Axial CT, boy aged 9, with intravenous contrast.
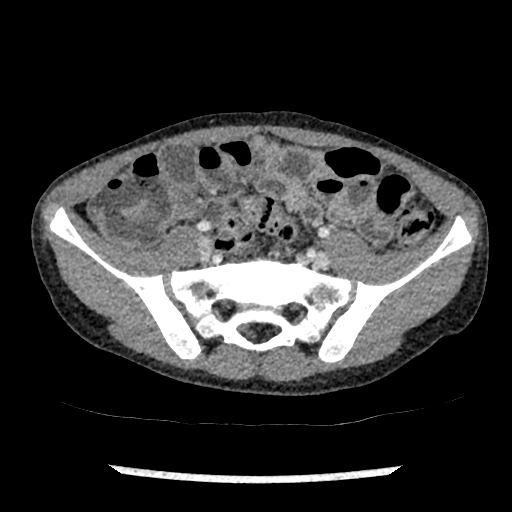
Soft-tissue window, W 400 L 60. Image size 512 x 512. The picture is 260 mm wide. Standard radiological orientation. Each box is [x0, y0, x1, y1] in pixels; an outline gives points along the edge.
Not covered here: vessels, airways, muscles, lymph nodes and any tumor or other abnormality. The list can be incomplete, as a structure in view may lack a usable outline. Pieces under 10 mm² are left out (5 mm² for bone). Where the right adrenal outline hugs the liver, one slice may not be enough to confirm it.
Structures:
Small intestine: outline 255,135 321,150 343,145 358,146 380,160 383,174 393,172 405,176 413,186 413,194 397,212 388,243 382,247 375,246 354,228 337,225 323,215 317,223 307,223 297,212 287,209 275,197 256,190 252,184 230,203 215,226 202,217 177,216 178,198 164,177 159,155 161,146 172,141 200,146. The large intestine is at outline 145,152 156,154 163,179 173,192 177,206 173,219 158,242 144,248 131,248 107,240 89,216 87,205 91,196 104,183 124,172 136,156; outline 251,195 268,195 274,198 283,211 297,221 299,228 297,235 290,241 282,241 266,231 257,230 254,234 257,248 254,251 247,254 227,254 215,251 213,248 214,237 222,216 226,212 237,211 240,208 238,200; outline 411,202 414,202 420,209 431,208 434,212 435,220 430,232 420,242 407,250 403,250 398,244 396,238 396,223 401,210. Bones: outline 59,208 63,209 84,243 107,264 130,276 161,276 166,295 197,340 200,350 195,357 184,359 171,348 146,305 132,287 85,251 51,230 50,223; outline 258,260 300,263 319,274 348,280 351,285 349,297 332,312 317,338 311,336 304,340 297,337 291,345 257,350 227,343 220,333 204,336 197,329 201,319 189,312 174,294 170,283 172,272 with a hole 225,297 235,301 235,315 227,322 220,322 210,312 210,306 216,299 with a hole 291,301 308,308 307,317 295,326 279,315 279,307 with a hole 251,320 270,321 282,330 264,343 253,344 236,330 239,324; outline 458,216 463,220 471,240 431,263 386,295 366,320 346,354 337,361 323,360 319,355 322,343 338,318 353,303 358,282 379,286 392,283 407,275 433,254. Skin surface at outline 259,111 297,112 351,127 442,168 471,188 481,202 487,221 488,259 481,301 463,329 367,385 317,395 282,396 224,391 165,377 92,345 63,320 42,282 32,248 34,210 49,185 78,164 166,126 208,114.